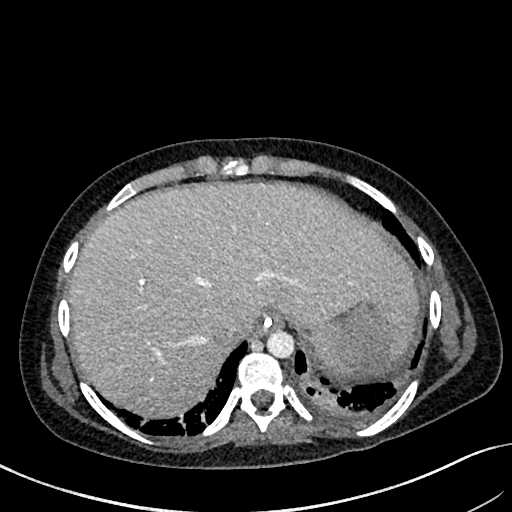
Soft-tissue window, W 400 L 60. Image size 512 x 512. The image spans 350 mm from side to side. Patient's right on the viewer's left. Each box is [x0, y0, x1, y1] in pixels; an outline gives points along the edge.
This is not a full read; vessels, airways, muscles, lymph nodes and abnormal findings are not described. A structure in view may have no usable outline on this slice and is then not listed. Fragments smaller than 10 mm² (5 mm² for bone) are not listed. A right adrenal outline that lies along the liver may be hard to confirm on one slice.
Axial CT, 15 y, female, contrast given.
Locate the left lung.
At [295, 352, 306, 373]; [338, 382, 395, 409]; outline 386,210 389,211 399,221 406,233 413,241 417,249 419,259 418,263 413,259 396,237 383,226 381,216 383,212; [412, 345, 420, 364].
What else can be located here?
- Liver: outline 234,180 283,182 315,188 335,198 374,227 403,257 415,282 418,315 411,342 399,361 386,369 391,357 392,334 386,316 371,300 322,321 310,330 303,329 279,311 267,309 254,318 244,336 227,353 208,389 194,404 168,417 131,411 94,386 76,355 70,319 70,286 78,255 89,235 110,213 140,195 184,184
- Right lung: outline 242,343 246,345 246,352 237,365 235,380 229,395 216,417 210,423 207,423 200,432 194,435 152,435 130,426 118,414 119,410 125,410 144,420 180,419 186,412 203,401 214,388 222,365 231,352
- Esophagus: [249, 311, 285, 340]
- Vertebral canal: [251, 389, 274, 408]
- Spleen: outline 365,302 374,304 385,318 390,334 390,349 381,373 369,378 353,379 326,366 314,353 308,339 320,325 346,316
- Bone: [58, 300, 69, 335]; [63, 242, 77, 271]; outline 82,383 88,386 101,403 128,429 135,432 149,441 150,443 143,442 124,433 98,413 84,395 80,386; outline 128,184 135,192 109,210 107,207 110,202; outline 252,353 266,354 277,362 281,372 280,385 283,388 288,386 294,391 311,419 306,419 294,408 288,399 291,394 288,392 282,396 284,407 262,431 252,417 240,407 242,403 240,396 232,408 227,422 215,432 204,435 205,429 219,415 232,391 235,388 242,387 238,369 242,360 with a hole 261,388 275,394 274,402 269,408 272,413 268,416 256,415 254,413 256,409 250,401 250,395; [224, 161, 236, 173]; [236, 166, 247, 174]; outline 352,178 367,184 385,196 392,203 395,208 395,211 392,211 385,207 369,194 352,183; outline 413,382 416,383 414,396 409,405 398,418 388,426 371,435 359,435 357,433 366,429 383,417 397,403 407,388; outline 419,237 431,248 433,252 433,261 430,264 426,262 421,254 417,240; [430, 291, 441, 327]
- Body surface (skin): outline 265,137 312,140 362,154 396,172 432,204 469,256 491,301 502,345 501,367 494,384 479,398 414,431 369,449 297,465 261,469 153,467 105,457 58,437 40,420 28,399 20,371 19,340 36,267 63,214 105,172 150,150 190,140